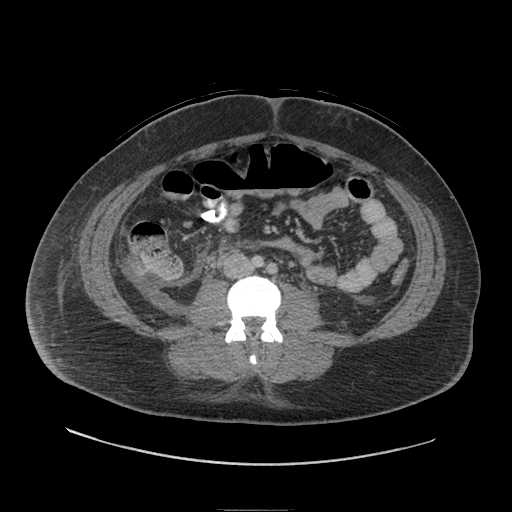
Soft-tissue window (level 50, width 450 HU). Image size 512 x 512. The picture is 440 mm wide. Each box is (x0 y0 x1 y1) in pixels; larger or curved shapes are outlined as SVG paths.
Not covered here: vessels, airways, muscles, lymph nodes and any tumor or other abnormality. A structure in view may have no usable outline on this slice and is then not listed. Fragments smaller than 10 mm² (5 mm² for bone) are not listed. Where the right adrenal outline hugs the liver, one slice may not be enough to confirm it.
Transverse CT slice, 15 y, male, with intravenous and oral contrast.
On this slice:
The large intestine is at outline M148 219H154L165 227L169 247L183 262V273L175 281L161 279L148 272L128 252L127 234L129 228L135 222Z; outline M270 140L299 144L330 160L335 167L333 176L327 182L298 195L277 194L271 198H261L243 193L231 197L213 185L197 181L191 174V166L200 160L215 158L251 142Z; outline M403 258H407L408 261L405 274L402 281L398 285H394L391 282V278L396 267Z. Small intestine: outline M175 168L188 173L197 183L219 190L232 203L242 201L243 209L239 229L234 233H230L218 223L203 219L198 213L206 208L197 193H192L183 199H174L164 195L159 187L161 177L167 171Z; outline M354 175L366 178L372 184L375 190L372 197L383 204L385 214L398 225L397 236L403 250L397 261L384 273H379L364 289L349 293L312 282L290 251L263 245L260 241L286 235L321 254L320 262L335 266L337 276L344 274L364 256H370L378 241L370 231V224L360 216L359 202L350 197L344 207L330 211L318 229L308 224L289 203L294 197L307 201L337 185L344 187L346 179Z. The skeleton is at outline M251 276L267 279L279 291L280 303L274 316L275 326L282 338L280 342L275 340L271 342L264 341L261 338L263 332L261 327L266 319L258 315L243 316L241 318L244 323L245 339L229 342L225 340L226 334L232 325V313L227 301L228 293L239 280Z; (250 355 256 363). The outer skin contour is at outline M235 93L322 98L362 110L398 131L444 180L471 231L481 277L473 316L471 356L465 371L451 387L402 409L349 421L310 425L221 423L152 415L117 405L66 383L44 364L28 330L26 286L38 244L68 191L95 162L145 123L185 104Z.